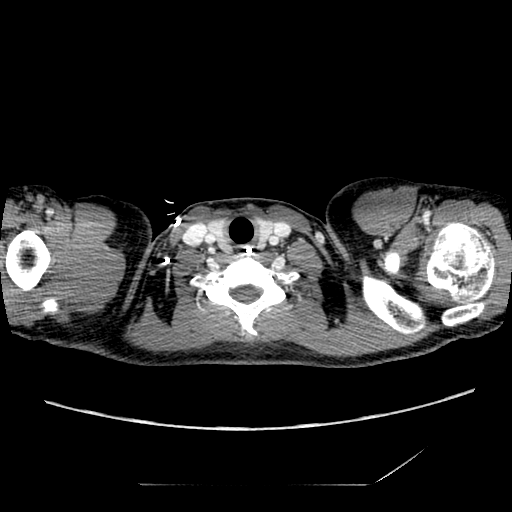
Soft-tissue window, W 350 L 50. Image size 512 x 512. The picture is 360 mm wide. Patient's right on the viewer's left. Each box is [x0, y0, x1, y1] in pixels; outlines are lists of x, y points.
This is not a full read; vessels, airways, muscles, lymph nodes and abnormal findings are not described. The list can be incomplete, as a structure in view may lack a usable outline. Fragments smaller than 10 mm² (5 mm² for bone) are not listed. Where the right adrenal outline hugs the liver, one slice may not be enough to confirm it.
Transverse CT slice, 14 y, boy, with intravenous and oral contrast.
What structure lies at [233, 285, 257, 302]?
Vertebral canal.
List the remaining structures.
Esophagus: [234, 245, 259, 257]
Bone: [5, 230, 50, 290]; [43, 299, 56, 311]; outline 249,258 274,272 283,274 295,272 298,275 297,278 286,283 275,273 272,274 271,277 283,291 285,297 280,302 269,306 269,310 266,308 261,310 254,318 252,328 256,332 255,334 251,334 242,327 237,314 231,308 214,303 206,295 204,289 191,282 196,276 199,276 195,281 197,283 204,282 207,285 211,282 210,279 206,280 209,273 213,271 222,272 231,263 with a hole 241,283 252,283 264,291 254,302 247,305 242,304 232,299 228,294 228,289 231,286; outline 365,277 384,282 399,296 416,305 420,310 422,326 412,333 404,332 395,329 380,318 370,308 365,299; [385, 253, 399, 272]; outline 453,223 463,224 475,230 490,248 489,255 493,259 491,282 488,288 474,299 457,295 454,297 449,290 435,287 427,278 427,266 435,251 436,241 445,237 444,234 439,234; [443, 302, 483, 325]
Body surface (skin): outline 375,177 473,188 491,192 502,199 510,217 511,282 503,317 495,329 480,337 454,341 424,355 366,367 205,363 155,366 125,363 88,351 28,339 19,335 10,324 1,296 1,215 9,194 19,186 46,186 71,198 99,195 123,200 137,207 156,229 161,229 193,204 226,198 279,200 318,215 340,189 352,182